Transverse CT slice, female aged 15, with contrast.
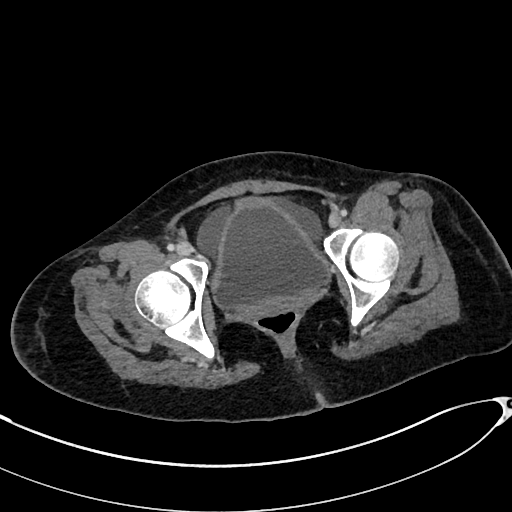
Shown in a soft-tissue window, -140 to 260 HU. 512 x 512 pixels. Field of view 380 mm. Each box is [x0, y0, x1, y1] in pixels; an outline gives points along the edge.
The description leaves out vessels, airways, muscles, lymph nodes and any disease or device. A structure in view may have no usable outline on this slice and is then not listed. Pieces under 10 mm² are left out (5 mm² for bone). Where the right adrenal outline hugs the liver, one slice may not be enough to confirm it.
Anatomy:
Right femoral head: [134, 270, 190, 328]
Urinary bladder: outline 246,196 262,196 279,204 302,227 325,256 329,267 325,283 262,305 217,305 210,282 216,267 220,234 235,200
Rectum: outline 287,308 296,308 299,311 299,315 292,331 292,339 295,350 288,356 284,353 277,338 259,327 254,322 255,319 261,316
Left femoral head: [350, 232, 398, 281]
Other bones: outline 185,258 203,261 208,267 201,300 201,319 203,328 214,350 214,354 210,358 190,345 170,337 165,332 168,327 181,320 195,307 196,292 193,286 181,274 170,268 173,263; outline 342,228 357,228 362,231 350,242 345,252 344,264 347,272 357,280 364,279 378,282 390,276 392,278 387,291 369,308 355,325 351,322 352,308 350,289 343,274 324,247 324,240 335,231
Skin surface: outline 255,152 294,152 372,170 425,174 454,188 474,209 510,261 511,344 493,353 450,363 347,405 299,417 249,423 164,421 102,409 51,389 23,367 12,347 12,317 22,294 41,271 184,172 215,160